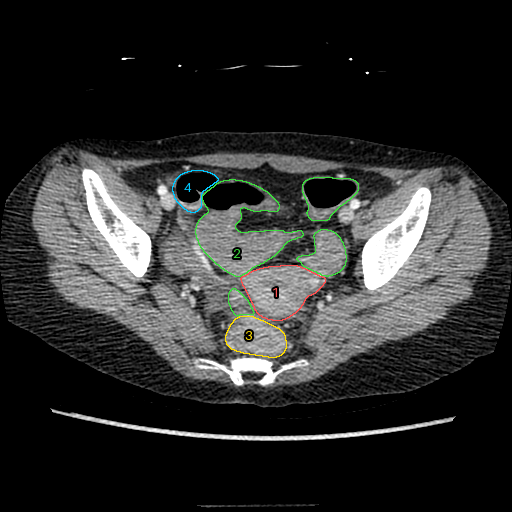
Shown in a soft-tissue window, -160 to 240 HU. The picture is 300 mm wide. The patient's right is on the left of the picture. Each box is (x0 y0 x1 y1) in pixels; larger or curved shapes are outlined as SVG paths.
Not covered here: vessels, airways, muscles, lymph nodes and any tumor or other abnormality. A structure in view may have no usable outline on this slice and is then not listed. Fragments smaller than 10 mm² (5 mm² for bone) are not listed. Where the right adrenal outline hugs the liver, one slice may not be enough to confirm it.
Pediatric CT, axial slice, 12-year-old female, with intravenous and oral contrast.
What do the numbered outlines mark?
1: uterus with cervix
2: large bowel
3: rectum
4: small bowel
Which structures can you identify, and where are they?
Small bowel: outline M191 170L207 171L214 174L218 178L216 182L202 192L201 207L195 212H190L184 209L174 198L172 191V186L175 179L180 174Z
Large bowel: outline M229 179L254 184L267 191L279 204L277 211L241 208V218L235 225L239 231L301 230L303 233L301 237L288 241L274 256L240 276L216 264L200 247L195 234L198 220L208 211L202 195L216 183Z; outline M232 288L238 290L248 300L254 312L253 314H240L237 316L233 313L228 303V293Z; outline M320 229H327L335 232L340 237L345 248V265L339 272L328 276L321 275L303 266L296 259L298 256L308 255L315 251L313 235Z; outline M313 177L350 178L358 183V190L349 200L341 205L329 219L311 220L306 213L308 205L302 192V184L305 180Z
Rectum: outline M239 316H253L279 328L285 335L286 348L284 352L276 357H268L243 353L231 349L226 344L225 335L230 324Z
Uterus with cervix: outline M280 265L300 266L324 277L325 282L315 293L305 299L295 313L282 320H272L262 317L256 312L240 278L259 268Z
Bone: outline M85 169H90L98 175L111 200L149 237L151 246L149 262L145 272L140 277L134 275L121 262L93 222L88 210L83 183L82 174Z; outline M242 358H254L271 362L270 368L273 373L280 370L283 366L290 365L293 363L295 364L292 367L282 370L274 377L270 383L265 384L260 383V381L267 373L265 371L241 369L239 373L243 382L241 384H236L232 380L230 375L224 370L219 367L216 368L217 367L213 364L205 361L209 360L215 362L224 366L226 369L232 371V361Z; outline M421 187L429 191L430 202L418 242L406 261L391 278L378 288L369 289L364 283L361 261L365 244L374 234L402 213Z
Body surface (skin): outline M214 130L346 136L394 147L440 152L464 162L497 194L510 212V299L493 346L462 369L405 393L285 407L218 405L160 395L115 379L51 347L10 318L1 300V211L14 187L43 156L65 142L82 138L152 141Z